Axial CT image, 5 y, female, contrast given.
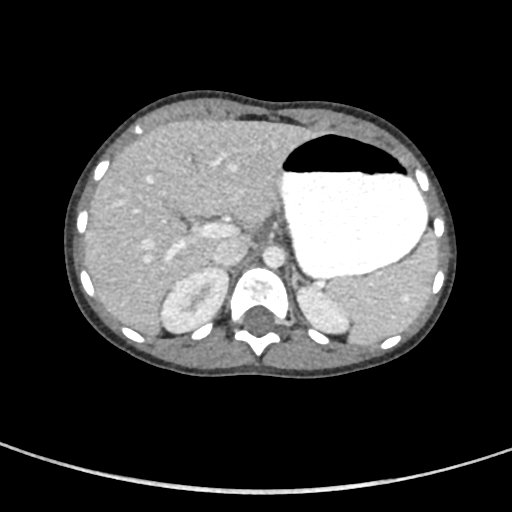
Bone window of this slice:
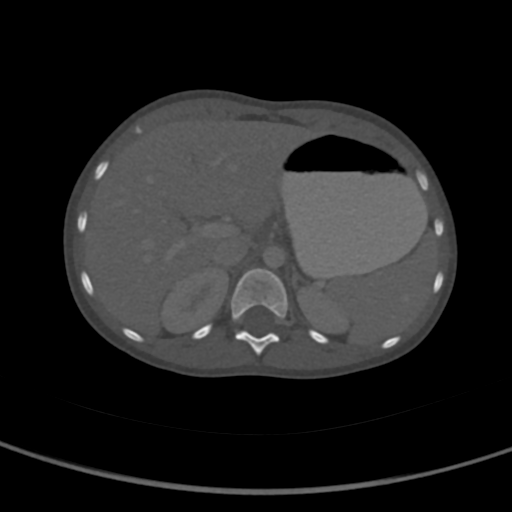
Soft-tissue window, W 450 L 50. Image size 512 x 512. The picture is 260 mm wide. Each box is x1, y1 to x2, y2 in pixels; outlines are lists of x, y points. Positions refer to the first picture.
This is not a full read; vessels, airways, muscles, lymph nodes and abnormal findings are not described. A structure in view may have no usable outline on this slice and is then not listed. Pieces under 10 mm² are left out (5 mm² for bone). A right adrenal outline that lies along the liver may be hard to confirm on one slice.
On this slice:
- Spinal canal: x1=243 y1=306 x2=273 y2=335
- Liver: outline [198, 120, 280, 123, 318, 132, 293, 144, 280, 158, 274, 179, 273, 207, 250, 239, 219, 242, 209, 263, 172, 284, 158, 306, 161, 329, 158, 333, 147, 334, 112, 315, 94, 289, 85, 256, 90, 205, 109, 168, 132, 144, 160, 126]; 71.6 cm²
- Spleen: outline [429, 227, 437, 246, 436, 266, 430, 293, 419, 313, 405, 328, 375, 343, 349, 343, 350, 319, 326, 292, 327, 284, 335, 278, 367, 276, 405, 260, 415, 251]; 16.9 cm²
- Stomach: outline [323, 133, 344, 134, 375, 143, 395, 154, 409, 169, 424, 199, 427, 222, 417, 243, 399, 260, 364, 274, 328, 278, 309, 277, 299, 269, 279, 196, 277, 171, 287, 151]; 44.0 cm²
- Left adrenal gland: x1=291 y1=262 x2=309 y2=290
- Right kidney: outline [207, 267, 221, 268, 227, 274, 227, 288, 219, 308, 206, 322, 195, 329, 179, 333, 168, 331, 161, 320, 161, 309, 167, 294, 185, 277]; 8.1 cm²
- Left kidney: x1=298 y1=286 x2=348 y2=333; 4.1 cm²
- Bones: x1=77 y1=211 x2=87 y2=232; x1=81 y1=271 x2=94 y2=295; x1=94 y1=161 x2=108 y2=180; x1=122 y1=327 x2=143 y2=342; x1=192 y1=323 x2=211 y2=339; x1=230 y1=268 x2=288 y2=320; outline [242, 330, 245, 330, 257, 338, 260, 338, 272, 332, 279, 337, 279, 341, 269, 343, 259, 354, 257, 354, 246, 341, 237, 340, 235, 338, 236, 332]; x1=308 y1=329 x2=328 y2=344; x1=381 y1=335 x2=400 y2=348; x1=416 y1=170 x2=428 y2=190; x1=432 y1=271 x2=443 y2=293; x1=434 y1=218 x2=443 y2=236
- Skin surface: outline [193, 90, 217, 90, 274, 101, 325, 101, 354, 106, 383, 118, 416, 146, 433, 170, 447, 201, 454, 227, 456, 262, 447, 301, 434, 325, 414, 347, 385, 363, 327, 377, 202, 376, 179, 373, 142, 361, 109, 342, 90, 324, 72, 293, 64, 256, 66, 212, 76, 182, 97, 149, 131, 115, 160, 98]